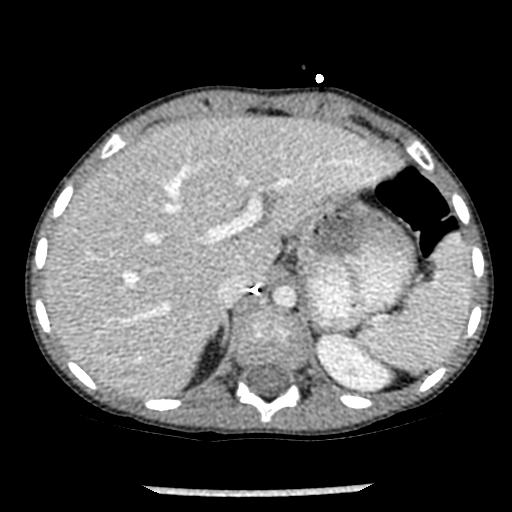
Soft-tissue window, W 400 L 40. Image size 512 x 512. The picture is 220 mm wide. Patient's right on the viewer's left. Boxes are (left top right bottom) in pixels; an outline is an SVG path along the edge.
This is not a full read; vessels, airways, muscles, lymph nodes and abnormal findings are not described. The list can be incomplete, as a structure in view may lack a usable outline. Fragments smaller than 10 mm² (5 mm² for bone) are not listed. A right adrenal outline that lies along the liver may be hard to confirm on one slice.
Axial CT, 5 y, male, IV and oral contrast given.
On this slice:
Liver: outline M228 116L321 122L361 136L394 153L403 164L312 215L281 238L267 269L214 324L187 379L174 395L131 396L118 393L103 385L73 357L54 329L46 301L47 265L54 236L82 187L103 165L137 140L170 124Z
Right adrenal gland: (212 313 229 353)
Spinal canal: (250 366 286 396)
Stomach: outline M345 202L369 204L393 217L413 241L416 267L393 308L373 311L352 330H317L308 320L300 288L299 242L312 221Z
Left kidney: outline M327 333L343 336L357 342L372 358L394 373L393 381L376 392H370L352 388L331 377L323 368L317 354L318 341L323 334Z
Spleen: outline M456 231L463 238L468 252L470 294L461 333L450 353L429 369L411 371L369 351L358 339L360 331L370 320L395 315L408 307L416 288L434 276L436 252Z
Large intestine: outline M410 163L420 168L446 194L462 226L452 230L427 260L420 256L415 234L385 207L365 198L373 187Z
Bones: (35 238 47 267); (35 300 50 331); (53 186 72 216); (68 362 95 388); (102 134 124 157); (146 399 179 410); outline M240 383L244 384L251 393L266 404H270L284 395L292 386L296 388L298 397L295 401V405L281 407L276 410L267 421H263L261 412L254 405L242 402L240 400L241 397L237 393Z; (341 395 370 408); (407 142 432 169); (420 368 444 391); (452 194 469 223); (467 307 480 335); (472 247 483 276)
Skin surface: outline M310 84H326L351 92L404 120L433 146L467 192L487 240L493 273L489 322L469 363L442 392L423 405L360 429L332 435L188 433L119 417L87 402L58 376L45 359L34 337L26 308L25 272L30 242L38 219L59 182L111 126L160 97L210 85L286 88Z